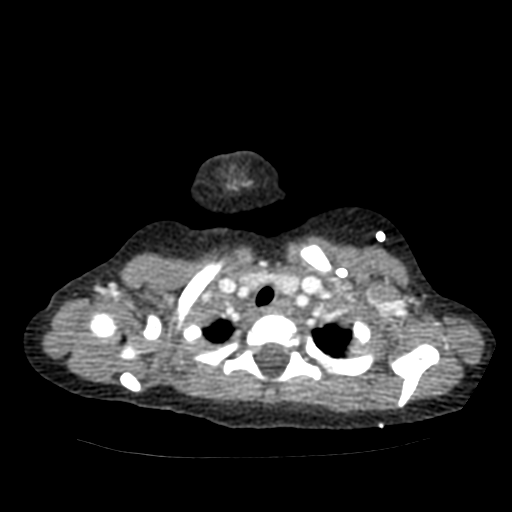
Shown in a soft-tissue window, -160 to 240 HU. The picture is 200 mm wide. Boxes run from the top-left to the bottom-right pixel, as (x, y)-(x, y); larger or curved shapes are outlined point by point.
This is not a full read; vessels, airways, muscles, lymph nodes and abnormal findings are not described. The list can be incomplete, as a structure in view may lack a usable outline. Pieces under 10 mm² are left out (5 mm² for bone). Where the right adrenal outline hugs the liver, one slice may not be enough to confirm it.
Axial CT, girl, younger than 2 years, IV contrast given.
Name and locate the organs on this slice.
The right lung is at (204, 319)-(233, 342). Vertebral canal at (257, 345)-(285, 371). Esophagus: (266, 298)-(292, 315). Left lung: outline (327, 326) (335, 326) (338, 329) (342, 331) (347, 331) (349, 333) (349, 339) (347, 343) (337, 353) (330, 353) (325, 351) (317, 344) (315, 340) (314, 332) (318, 329). Bone at (90, 314)-(115, 337); (120, 372)-(140, 391); (143, 316)-(161, 339); outline (210, 264) (219, 264) (219, 270) (199, 291) (179, 326) (179, 299) (183, 291) (194, 276); (184, 324)-(200, 342); (196, 343)-(237, 365); (223, 350)-(262, 378); outline (271, 314) (281, 315) (291, 321) (296, 329) (291, 336) (292, 338) (298, 339) (298, 343) (296, 345) (294, 344) (286, 346) (274, 341) (267, 341) (260, 345) (250, 345) (247, 342) (248, 333) (252, 329) (254, 324) (262, 317); (279, 352)-(321, 380); (300, 245)-(327, 267); outline (308, 337) (323, 354) (332, 359) (350, 359) (364, 355) (370, 355) (372, 357) (372, 361) (366, 370) (357, 375) (347, 375) (329, 371) (322, 363) (311, 356) (306, 351); (353, 321)-(370, 343); outline (423, 344) (427, 344) (433, 347) (437, 351) (439, 358) (436, 363) (432, 364) (424, 370) (418, 380) (415, 389) (403, 405) (400, 406) (398, 402) (400, 399) (404, 379) (393, 370) (392, 363) (398, 358) (411, 352). The body surface (skin) is at outline (237, 150) (250, 150) (268, 160) (276, 168) (287, 195) (282, 201) (251, 215) (258, 225) (278, 231) (337, 206) (355, 205) (375, 210) (388, 218) (404, 236) (431, 285) (444, 296) (472, 309) (487, 323) (495, 338) (493, 351) (476, 386) (457, 411) (415, 423) (350, 431) (231, 429) (169, 411) (81, 397) (51, 383) (33, 369) (24, 354) (22, 335) (27, 322) (53, 293) (107, 260) (146, 224) (161, 219) (197, 216) (200, 209) (189, 195) (196, 171) (212, 156).